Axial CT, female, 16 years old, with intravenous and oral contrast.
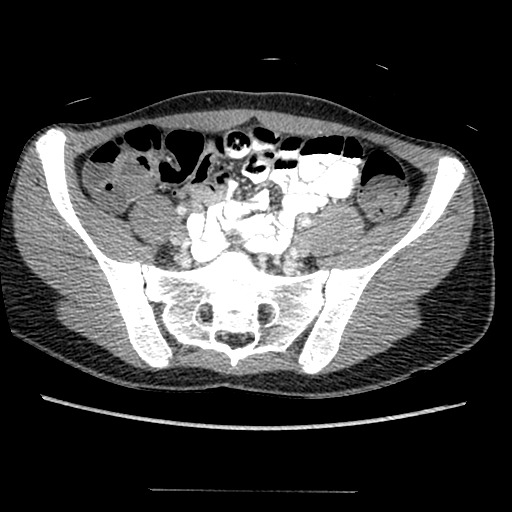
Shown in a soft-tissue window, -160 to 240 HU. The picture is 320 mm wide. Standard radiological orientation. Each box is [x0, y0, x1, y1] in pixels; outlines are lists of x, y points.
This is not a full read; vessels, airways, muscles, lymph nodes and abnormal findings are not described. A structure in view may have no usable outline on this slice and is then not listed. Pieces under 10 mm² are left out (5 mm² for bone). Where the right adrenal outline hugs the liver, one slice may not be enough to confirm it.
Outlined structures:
The large intestine is at outline 145,123 156,123 163,128 163,145 154,166 155,186 147,194 134,198 122,213 111,213 96,203 87,192 82,179 83,165 102,142; [225, 229, 242, 243]; outline 368,145 377,146 394,155 404,167 410,186 409,197 402,211 397,216 379,223 374,223 366,217 359,206 357,197 358,177. The small intestine is at outline 251,124 301,136 342,134 356,138 362,145 363,157 355,196 348,200 333,197 316,212 301,212 295,220 287,247 279,254 248,251 243,245 242,232 238,228 228,228 223,233 227,247 199,263 190,249 187,230 189,200 174,198 156,175 166,135 174,128 189,128 209,136 244,129. The bones are at outline 50,130 57,130 65,137 63,163 69,199 81,226 96,247 112,260 138,262 172,272 201,268 227,252 243,255 257,270 275,276 295,277 319,270 367,266 394,246 417,221 428,201 442,158 457,160 464,171 440,216 375,271 343,328 335,354 318,371 307,372 299,360 318,319 316,315 283,350 253,353 233,365 221,351 186,346 173,338 162,317 162,303 150,300 155,322 170,350 167,363 156,367 143,359 132,345 98,261 52,201 36,148 39,139 with a hole 204,302 209,302 214,311 209,324 201,324 195,319 198,306 with a hole 261,303 274,309 275,317 268,323 257,319 257,307 with a hole 219,329 235,333 250,331 254,338 247,346 232,349 215,340 214,334. Skin surface at outline 202,90 291,92 323,98 402,134 444,144 457,151 469,163 479,181 493,228 495,300 491,320 480,339 463,353 390,385 338,397 297,399 224,388 193,393 136,389 81,371 18,337 10,325 1,297 1,214 14,172 29,140 53,124 107,120 173,96.